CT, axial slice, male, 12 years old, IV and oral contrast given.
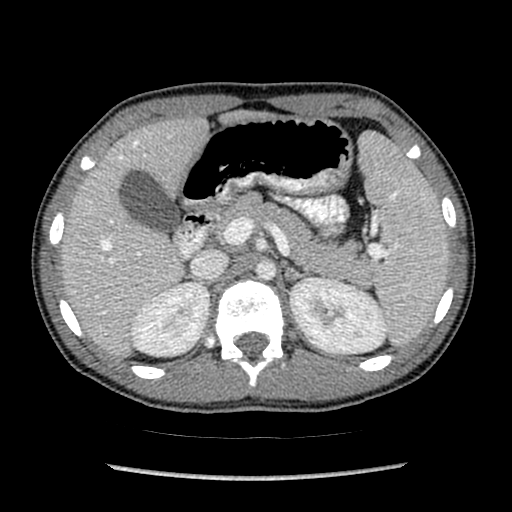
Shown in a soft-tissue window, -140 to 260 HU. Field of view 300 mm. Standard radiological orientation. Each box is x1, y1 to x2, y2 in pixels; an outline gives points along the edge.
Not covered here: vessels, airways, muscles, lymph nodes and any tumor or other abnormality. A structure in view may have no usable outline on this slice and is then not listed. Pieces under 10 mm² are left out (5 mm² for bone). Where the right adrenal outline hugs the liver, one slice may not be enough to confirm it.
Anatomy:
- Liver: outline [190, 117, 204, 118, 208, 128, 188, 158, 174, 199, 148, 171, 133, 166, 123, 172, 117, 189, 116, 201, 131, 219, 168, 235, 183, 266, 184, 276, 179, 283, 153, 294, 137, 308, 131, 318, 129, 332, 134, 350, 127, 356, 115, 356, 85, 329, 66, 291, 61, 254, 72, 202, 88, 173, 127, 133, 147, 124]; outline [233, 110, 270, 112, 282, 114, 284, 116, 273, 118, 245, 118, 229, 121, 226, 123, 220, 123, 217, 120, 219, 114]; area 63.8 cm²
- Gallbladder: outline [130, 169, 137, 169, 150, 175, 177, 206, 180, 218, 174, 231, 161, 231, 142, 223, 133, 218, 120, 204, 118, 198, 120, 186, 125, 173]; area 8.8 cm²
- Right kidney: outline [189, 282, 204, 285, 209, 293, 207, 320, 195, 345, 185, 353, 170, 357, 156, 357, 139, 351, 134, 346, 131, 335, 137, 311, 153, 296]; area 15.5 cm²
- Duodenum: outline [192, 212, 213, 212, 218, 214, 220, 217, 203, 246, 190, 259, 182, 260, 173, 245, 172, 235, 178, 229, 184, 216]; area 5.1 cm²
- Stomach: outline [290, 117, 327, 118, 339, 124, 349, 135, 354, 146, 354, 160, 349, 182, 343, 189, 304, 196, 273, 192, 259, 185, 245, 190, 227, 205, 196, 211, 185, 211, 180, 207, 178, 192, 188, 161, 206, 136, 231, 122]; area 42.3 cm²
- Pancreas: outline [249, 190, 259, 192, 264, 202, 271, 201, 279, 207, 283, 205, 290, 209, 320, 241, 339, 239, 340, 244, 353, 238, 359, 241, 363, 246, 361, 251, 371, 260, 377, 260, 374, 285, 363, 289, 343, 279, 305, 269, 289, 257, 291, 247, 288, 239, 279, 224, 272, 219, 239, 215, 233, 217, 219, 231, 218, 226, 225, 210]; area 17.2 cm²
- Vertebral canal: outline [245, 332, 261, 332, 265, 334, 268, 338, 267, 345, 260, 352, 255, 354, 247, 354, 243, 352, 237, 346, 234, 340, 239, 334]
- Small bowel: outline [266, 192, 299, 198, 338, 194, 345, 199, 349, 206, 350, 215, 346, 224, 347, 230, 341, 235, 320, 239, 316, 234, 317, 228, 309, 220, 292, 207, 276, 201]; area 6.9 cm²
- Left adrenal: outline [281, 258, 287, 260, 287, 265, 296, 270, 300, 274, 304, 272, 309, 272, 313, 273, 313, 275, 306, 276, 296, 280, 285, 280, 284, 273, 286, 269, 280, 263]; area 1.1 cm²
- Left kidney: outline [309, 277, 336, 280, 370, 295, 379, 305, 385, 323, 385, 337, 379, 346, 355, 354, 333, 354, 314, 346, 302, 332, 289, 305, 291, 288]; area 19.8 cm²
- Spleen: outline [369, 129, 387, 137, 426, 179, 437, 200, 446, 234, 447, 272, 443, 290, 427, 324, 403, 345, 395, 345, 388, 339, 386, 320, 375, 288, 376, 271, 387, 257, 388, 247, 382, 236, 377, 211, 366, 196, 357, 157, 358, 137]; area 41.6 cm²
- Bone: outline [59, 213, 63, 217, 64, 227, 61, 238, 57, 243, 54, 244, 50, 241, 49, 231, 55, 217]; outline [61, 300, 67, 303, 75, 316, 80, 328, 80, 335, 77, 335, 71, 330, 65, 322, 60, 310]; x1=81 y1=156 x2=94 y2=169; outline [133, 366, 155, 367, 163, 370, 164, 373, 158, 378, 142, 378, 133, 371]; outline [248, 280, 259, 282, 272, 290, 279, 301, 283, 320, 280, 340, 282, 355, 273, 358, 258, 372, 254, 385, 250, 384, 250, 376, 239, 362, 244, 361, 254, 367, 264, 361, 266, 359, 262, 353, 270, 342, 269, 337, 259, 331, 245, 331, 235, 336, 233, 340, 234, 345, 242, 353, 241, 357, 236, 361, 232, 358, 223, 359, 222, 345, 215, 326, 219, 301, 224, 292, 237, 283]; outline [382, 355, 387, 355, 391, 358, 388, 364, 381, 369, 370, 371, 360, 367, 360, 364, 362, 362, 370, 358]; x1=406 y1=145 x2=419 y2=158; outline [448, 289, 452, 290, 451, 302, 445, 315, 436, 323, 434, 321, 436, 309, 441, 297]; outline [444, 198, 447, 198, 451, 202, 455, 212, 455, 223, 453, 226, 451, 226, 443, 216, 442, 201]
- Body surface (skin): outline [195, 82, 347, 82, 367, 86, 401, 107, 437, 146, 454, 171, 469, 205, 475, 239, 475, 275, 469, 305, 458, 330, 441, 356, 420, 377, 385, 395, 332, 411, 180, 413, 156, 409, 124, 397, 79, 372, 62, 355, 44, 324, 32, 282, 32, 236, 44, 193, 73, 146, 115, 105, 142, 92]